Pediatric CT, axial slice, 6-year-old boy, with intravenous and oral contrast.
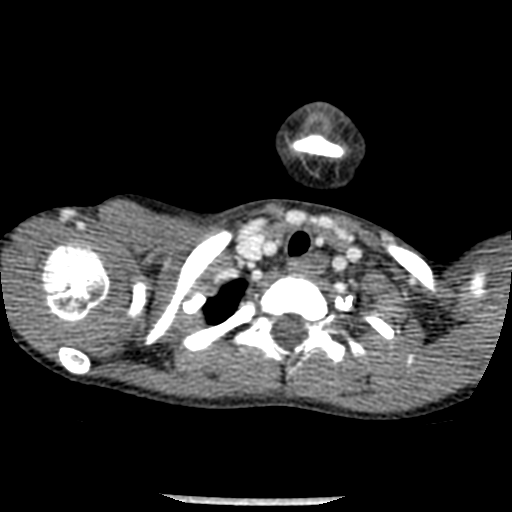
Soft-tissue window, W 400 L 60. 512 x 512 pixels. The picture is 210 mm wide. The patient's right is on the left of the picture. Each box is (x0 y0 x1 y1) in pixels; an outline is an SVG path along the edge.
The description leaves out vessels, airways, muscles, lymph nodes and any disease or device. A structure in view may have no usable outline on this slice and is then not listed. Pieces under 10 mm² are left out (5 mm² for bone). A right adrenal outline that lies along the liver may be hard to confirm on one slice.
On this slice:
Right lung: outline M237 280L243 281L245 283V289L234 311L224 320L218 323H210L206 319L204 313V306L206 302L209 298L214 296L223 286Z
Vertebral canal: outline M288 315L299 318L303 322L305 327V335L303 339L293 347H285L280 345L276 341L274 336L275 323L281 317Z
Esophagus: outline M315 251L323 252L329 258L328 266L323 272L302 273L294 269L293 263L296 259Z
Bone: outline M60 246L88 249L93 252L100 261L109 282L105 297L90 307L82 318L73 321L61 318L51 311L47 296L53 294L44 288L43 274L47 272L44 268L46 262L52 252Z; outline M62 347L72 348L85 355L89 361L87 371L83 373H76L70 371L60 360L59 351Z; (128 282 145 316); outline M222 231L230 234L223 245L222 250L195 279L189 291L180 301L171 323L163 334L152 342L147 343L148 335L162 316L175 293L181 269L187 258L199 244Z; (182 292 205 314); outline M249 302L254 307V313L249 321L240 323L229 329L203 349L193 351L184 345V340L188 336L202 329L217 326L223 323L243 305Z; outline M261 317H264L271 322L269 334L274 343L278 347L287 352L280 353V359L267 357L260 348L255 346H249L242 343H237L235 341V338L240 333L249 329L254 322Z; outline M288 276L295 278L301 277L317 287L327 308L323 317L312 321L292 311L275 315L262 309L260 302L265 292L275 282Z; outline M310 135L321 136L327 141L339 146L343 150V153L338 157H332L310 153L306 151H298L293 147V144L296 141Z; outline M331 315H333V318L328 323H325L321 328L323 330H331L332 331H329L327 333L330 338L344 348V354L342 358L339 361L335 362L330 357H328L324 350L319 347H315L313 349L315 351H305L303 349L297 351L295 349L309 337V329L306 325H316L318 322L324 320Z; (336 299 345 309); (349 340 364 355); (366 314 393 339); outline M390 245L403 248L415 254L428 266L431 271L433 280V289H430L424 285L389 252L388 246Z; (471 274 483 296)
Body surface (skin): outline M311 103H326L341 110L355 124L363 140V156L357 170L334 197L343 208L436 258L450 257L494 235H510L511 280L507 301L510 307L479 379L462 400L430 415L395 421L354 420L280 407L187 408L72 381L49 370L21 347L1 306L4 302L0 281L1 233L45 210L92 204L125 194L204 211L287 195L293 191L294 185L278 155L277 135L293 112Z